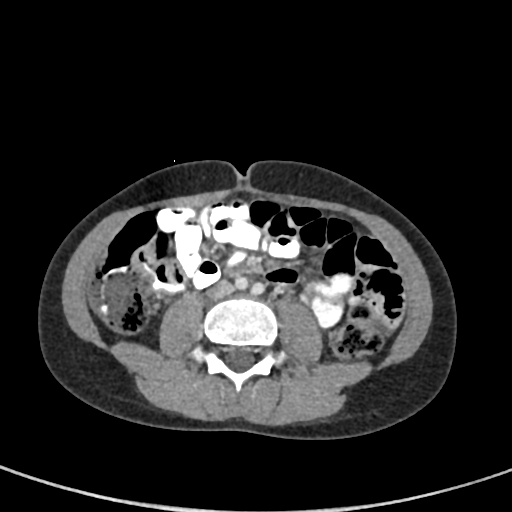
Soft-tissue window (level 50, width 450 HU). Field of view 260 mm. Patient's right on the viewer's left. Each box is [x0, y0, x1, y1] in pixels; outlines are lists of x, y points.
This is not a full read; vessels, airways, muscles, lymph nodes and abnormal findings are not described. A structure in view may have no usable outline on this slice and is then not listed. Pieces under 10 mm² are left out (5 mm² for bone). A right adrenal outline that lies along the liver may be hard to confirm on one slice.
CT, axial slice, 6-year-old girl, with contrast.
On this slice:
Large bowel: outline 149,208 157,209 159,228 173,234 176,257 188,284 182,292 174,295 149,295 146,325 135,333 122,335 104,325 91,310 86,298 86,276 112,234 129,217; [331, 300, 386, 359]. The small bowel is at outline 251,198 320,208 331,215 348,218 363,233 379,237 397,259 405,279 406,306 398,327 387,335 374,307 360,298 344,311 334,326 322,328 310,308 300,299 298,287 275,285 262,279 263,273 281,260 261,251 252,251 248,255 247,271 243,275 221,276 205,288 195,288 177,255 174,234 162,230 158,223 158,211 172,205 203,208 219,200. The bone is at outline 196,349 199,349 203,354 214,354 230,370 235,373 243,373 247,371 269,354 275,359 282,358 282,360 277,365 274,362 271,365 269,372 267,374 255,373 247,377 241,383 239,390 237,390 234,381 224,373 209,373 207,362 199,360 194,355 193,353; outline 234,299 259,302 270,309 277,324 276,335 270,344 236,345 219,343 212,341 207,336 204,331 204,322 209,311 222,302. Body surface (skin): outline 198,160 218,160 239,167 268,160 319,166 373,192 420,230 445,268 453,291 456,316 455,347 449,372 439,391 425,406 402,421 371,433 338,439 303,440 241,431 189,431 143,425 101,411 59,383 46,364 38,334 40,292 56,250 86,215 122,189 163,168.